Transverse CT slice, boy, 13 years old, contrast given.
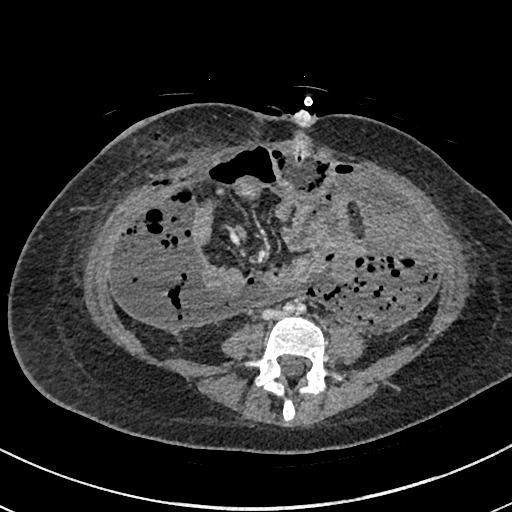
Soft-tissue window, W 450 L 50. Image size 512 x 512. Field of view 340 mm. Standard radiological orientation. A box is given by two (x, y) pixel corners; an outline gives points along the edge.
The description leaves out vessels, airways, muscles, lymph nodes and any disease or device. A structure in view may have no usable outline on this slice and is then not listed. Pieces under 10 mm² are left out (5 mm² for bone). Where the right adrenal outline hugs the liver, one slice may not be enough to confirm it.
Structures:
- Small intestine: outline (204, 198) (209, 198) (212, 201) (213, 225) (209, 242) (202, 246) (203, 253) (207, 261) (213, 266) (220, 268) (236, 268) (241, 273) (243, 280) (241, 286) (238, 288) (210, 288) (203, 282) (202, 262) (194, 241) (193, 226) (198, 204); outline (282, 146) (310, 148) (332, 156) (331, 174) (347, 199) (348, 223) (358, 252) (351, 261) (327, 267) (305, 279) (274, 283) (268, 272) (295, 258) (281, 234) (285, 224) (275, 212) (276, 205) (282, 200) (266, 186) (260, 191) (259, 199) (249, 201) (236, 193) (234, 185) (246, 177) (262, 184) (275, 183) (277, 174) (270, 151)
- Bones: outline (286, 317) (307, 320) (322, 334) (325, 358) (322, 363) (325, 372) (324, 387) (316, 394) (300, 391) (301, 388) (308, 385) (306, 375) (312, 368) (312, 362) (307, 356) (294, 353) (283, 353) (276, 358) (280, 374) (273, 381) (283, 386) (282, 394) (278, 395) (265, 389) (263, 385) (256, 384) (260, 367) (250, 363) (255, 363) (263, 358) (273, 328); (283, 400)-(294, 420)
- Skin surface: outline (191, 102) (221, 102) (270, 113) (307, 108) (317, 114) (356, 114) (390, 124) (433, 150) (510, 216) (511, 378) (432, 419) (388, 437) (347, 449) (300, 455) (195, 449) (136, 437) (96, 423) (44, 396) (20, 367) (8, 330) (8, 294) (22, 248) (52, 201) (113, 138) (156, 112)